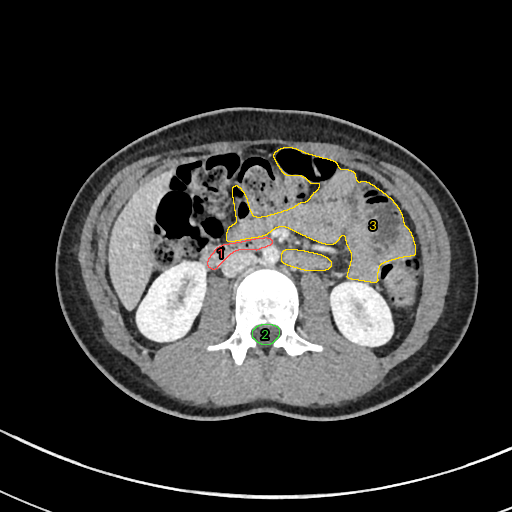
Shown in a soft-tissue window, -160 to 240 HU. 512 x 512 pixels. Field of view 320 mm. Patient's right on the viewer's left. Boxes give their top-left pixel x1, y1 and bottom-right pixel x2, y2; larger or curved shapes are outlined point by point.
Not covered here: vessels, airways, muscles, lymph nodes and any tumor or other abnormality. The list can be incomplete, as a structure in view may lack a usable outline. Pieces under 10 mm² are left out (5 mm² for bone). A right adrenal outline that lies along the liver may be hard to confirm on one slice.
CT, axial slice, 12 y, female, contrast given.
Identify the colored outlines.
1: duodenum
2: spinal canal
3: small intestine
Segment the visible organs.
- Liver: outline [169, 168, 173, 170, 151, 216, 149, 275, 137, 303, 129, 311, 120, 301, 108, 272, 107, 246, 110, 231, 120, 212, 139, 189]
- Right kidney: outline [186, 261, 200, 262, 206, 269, 206, 289, 201, 308, 185, 335, 169, 342, 152, 341, 139, 331, 135, 322, 136, 311, 154, 280, 165, 270]
- Large intestine: outline [224, 152, 236, 152, 242, 157, 252, 154, 265, 156, 283, 176, 303, 178, 309, 186, 308, 196, 284, 209, 256, 215, 244, 189, 232, 181, 227, 186, 227, 198, 220, 204, 212, 203, 206, 210, 222, 221, 225, 227, 223, 238, 204, 258, 180, 261, 154, 272, 151, 237, 154, 210, 174, 169, 181, 163]; outline [409, 257, 417, 257, 420, 259, 421, 275, 415, 302, 412, 308, 408, 312, 399, 312, 391, 306, 388, 300, 379, 278, 379, 271, 384, 264]
- Duodenum: outline [264, 237, 270, 238, 272, 240, 272, 243, 270, 245, 256, 250, 236, 250, 231, 253, 217, 268, 212, 269, 208, 267, 208, 258, 217, 247, 223, 244]
- Small intestine: outline [283, 147, 333, 160, 341, 169, 353, 171, 359, 182, 369, 182, 390, 197, 411, 232, 415, 254, 382, 263, 377, 273, 378, 280, 370, 282, 346, 276, 351, 253, 343, 235, 335, 243, 325, 244, 279, 226, 262, 236, 227, 241, 227, 229, 236, 221, 233, 186, 241, 188, 252, 214, 257, 217, 304, 202, 318, 188, 318, 183, 281, 171, 273, 154]; outline [285, 249, 297, 249, 321, 254, 331, 261, 331, 266, 325, 270, 304, 270, 287, 265, 281, 261, 281, 253]
- Spinal canal: outline [261, 324, 272, 324, 279, 328, 279, 335, 272, 343, 261, 344, 252, 337, 252, 330, 256, 326]
- Left kidney: outline [345, 281, 361, 282, 372, 287, 386, 302, 393, 322, 393, 334, 387, 342, 373, 347, 362, 346, 350, 341, 340, 332, 332, 314, 330, 293, 334, 286]
- Bones: outline [262, 269, 275, 270, 292, 282, 298, 300, 298, 314, 293, 329, 302, 339, 321, 346, 320, 351, 306, 350, 290, 355, 283, 347, 276, 347, 274, 342, 282, 331, 279, 326, 269, 321, 256, 324, 251, 329, 250, 335, 255, 346, 246, 350, 239, 365, 229, 348, 208, 349, 209, 346, 220, 344, 231, 337, 236, 328, 237, 288, 246, 276]
- Skin surface: outline [234, 107, 318, 112, 376, 132, 419, 159, 446, 187, 463, 214, 477, 261, 477, 295, 471, 319, 446, 361, 423, 383, 396, 401, 369, 413, 332, 421, 297, 419, 274, 413, 214, 421, 186, 419, 154, 409, 125, 393, 95, 365, 70, 330, 56, 288, 56, 250, 66, 214, 82, 185, 108, 158, 141, 136, 190, 116]